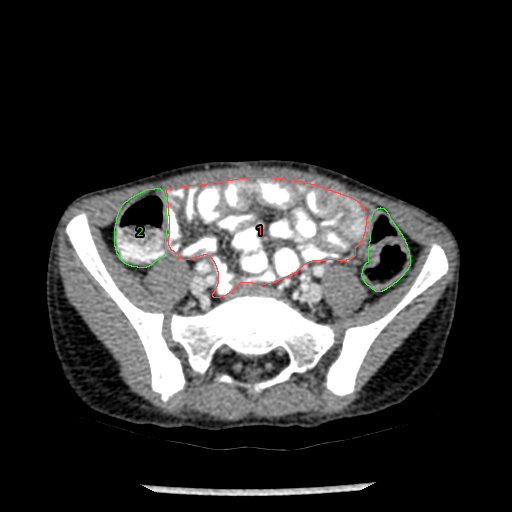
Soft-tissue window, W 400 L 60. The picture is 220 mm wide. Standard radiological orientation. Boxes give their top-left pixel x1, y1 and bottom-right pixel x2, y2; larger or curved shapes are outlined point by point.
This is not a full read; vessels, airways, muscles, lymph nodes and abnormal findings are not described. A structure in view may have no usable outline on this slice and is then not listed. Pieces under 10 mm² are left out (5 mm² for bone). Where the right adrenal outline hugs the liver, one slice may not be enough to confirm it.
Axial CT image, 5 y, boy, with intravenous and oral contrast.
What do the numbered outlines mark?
1: small intestine
2: large intestine
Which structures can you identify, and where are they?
The large intestine is at outline [154, 188, 160, 188, 163, 191, 165, 200, 167, 218, 165, 254, 149, 266, 131, 266, 124, 263, 116, 253, 114, 246, 116, 217, 125, 201, 146, 189]; outline [380, 207, 387, 211, 405, 239, 410, 255, 410, 265, 392, 285, 382, 291, 375, 291, 364, 282, 361, 273, 364, 264, 368, 261, 369, 221, 373, 211]. Small intestine: outline [247, 177, 298, 180, 357, 200, 364, 208, 366, 226, 355, 255, 346, 260, 313, 260, 274, 282, 241, 282, 226, 295, 213, 297, 218, 272, 212, 259, 204, 254, 185, 260, 168, 245, 166, 189]. Skeleton at outline [80, 214, 85, 215, 97, 253, 117, 288, 142, 311, 163, 315, 161, 334, 167, 348, 179, 360, 184, 380, 182, 388, 165, 401, 161, 398, 161, 394, 152, 388, 149, 361, 138, 333, 116, 302, 83, 264, 70, 240, 66, 228, 70, 221]; outline [244, 296, 287, 304, 307, 320, 327, 326, 333, 332, 332, 344, 313, 366, 300, 372, 293, 371, 287, 379, 258, 390, 255, 388, 257, 384, 274, 379, 291, 362, 280, 345, 256, 354, 243, 353, 222, 343, 211, 354, 206, 369, 203, 372, 195, 370, 186, 349, 172, 337, 172, 317, 204, 315, 225, 302]; x1=220 y1=376 x2=229 y2=382; outline [434, 244, 443, 250, 448, 266, 446, 272, 415, 296, 381, 329, 360, 364, 353, 390, 344, 395, 334, 393, 327, 387, 327, 375, 341, 353, 346, 331, 352, 327, 368, 325, 387, 315, 411, 289]. Outer skin contour: outline [232, 160, 291, 160, 322, 166, 409, 202, 432, 214, 449, 229, 460, 258, 455, 312, 441, 361, 418, 390, 376, 413, 326, 425, 255, 426, 227, 430, 159, 428, 126, 423, 98, 413, 77, 395, 58, 363, 46, 302, 48, 255, 62, 214, 75, 200, 90, 192, 181, 166].